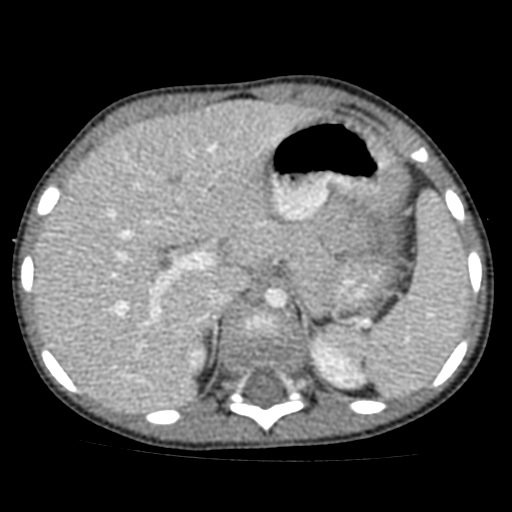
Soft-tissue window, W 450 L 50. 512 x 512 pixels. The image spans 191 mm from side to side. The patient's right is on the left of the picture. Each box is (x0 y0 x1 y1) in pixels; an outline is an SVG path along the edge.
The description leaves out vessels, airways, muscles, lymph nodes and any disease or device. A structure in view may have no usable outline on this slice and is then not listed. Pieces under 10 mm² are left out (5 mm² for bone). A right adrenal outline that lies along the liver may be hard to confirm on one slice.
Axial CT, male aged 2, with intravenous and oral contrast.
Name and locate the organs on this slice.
- Spinal canal: (243 365 283 406)
- Liver: outline M234 99L324 108L326 111L287 129L264 154L259 179L269 216L261 235L254 278L226 305L220 316L205 323L184 351L182 366L195 384V396L189 402L169 409L135 414L116 411L80 389L44 340L34 287V255L40 232L73 170L110 133L145 118Z
- Spleen: outline M425 187L434 190L442 199L463 247L470 294L469 313L460 338L432 379L409 395L389 398L378 390L362 363L329 340L322 331L327 323H334L366 333L406 294L418 250L416 200Z
- Stomach: outline M324 113L347 116L360 122L400 155L409 174V189L397 211L378 218L357 202L334 191L309 219L285 221L272 214L262 183L263 167L271 147L293 128Z; outline M361 253H375L391 259L399 270V276L386 298L368 314L358 316L338 313L332 307V291L336 277L341 266L349 257Z
- Pancreas: outline M271 221L307 232L324 247L338 265L330 289V306L323 317L316 318L310 313L300 296L290 270L277 259L270 257L262 246V239Z
- Small intestine: outline M335 194L349 200L376 220H384L404 212L408 228L405 269L390 255L371 250L351 253L339 263L327 246L299 223L318 216Z
- Right adrenal gland: (203 320 218 367)
- Left adrenal gland: outline M294 298H298L313 323L320 328L315 332L310 325H308V338L310 343L309 345L307 344L304 336L301 314L294 302Z
- Right kidney: (185 341 207 376)
- Left kidney: outline M318 332H320L330 343L346 351L357 360L367 377V381L364 385L353 389H342L330 384L321 376L316 369L311 356L312 338Z
- Skeleton: (21 256 33 291); (37 187 59 214); outline M44 350H47L53 356L76 388V391H71L66 388L52 375L42 357V352Z; (146 409 179 424); outline M293 392L299 395V400L303 404V406L296 411L280 416L266 429L253 418L247 415L239 414L233 411L230 407V405L234 402L231 397L236 393L240 396L242 403L257 406L263 410H266L274 405L290 401V396Z; (246 316 271 328); (351 400 384 414); (411 148 427 161); (433 341 466 386); (445 190 464 220); (467 252 481 291)
- Outer skin contour: outline M298 74L343 80L385 99L431 137L463 180L483 223L493 267L491 323L477 365L450 397L421 417L374 437L333 445L243 451L177 450L132 441L79 415L51 391L34 367L14 306L11 284L14 242L22 214L39 179L92 117L121 98L167 86Z